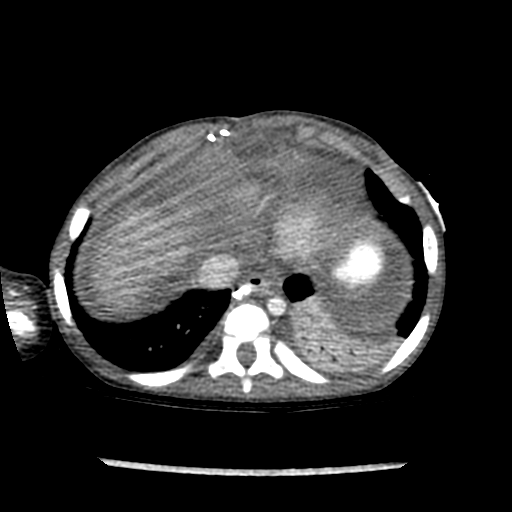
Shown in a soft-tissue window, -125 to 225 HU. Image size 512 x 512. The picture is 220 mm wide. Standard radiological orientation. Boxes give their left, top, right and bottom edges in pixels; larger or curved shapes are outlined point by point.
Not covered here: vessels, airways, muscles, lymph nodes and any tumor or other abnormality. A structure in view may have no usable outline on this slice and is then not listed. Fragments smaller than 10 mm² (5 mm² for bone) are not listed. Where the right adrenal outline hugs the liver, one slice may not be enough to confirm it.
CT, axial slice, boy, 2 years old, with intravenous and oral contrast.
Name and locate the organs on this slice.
Vertebral canal at left=236, top=342, right=256, bottom=367. Right lung at outline (223, 291) (228, 293) (229, 298) (224, 309) (213, 315) (212, 327) (182, 360) (163, 369) (129, 369) (107, 358) (86, 338) (74, 312) (74, 303) (94, 322) (124, 326) (153, 316) (163, 320) (164, 313) (187, 294) with a hole (200, 299) (210, 307) (198, 318) (195, 304). The left lung is at outline (367, 171) (371, 171) (382, 182) (396, 201) (413, 211) (421, 228) (422, 263) (426, 276) (425, 297) (417, 320) (407, 334) (400, 332) (398, 323) (414, 300) (414, 289) (417, 281) (414, 263) (416, 258) (400, 234) (375, 206) (366, 184). The heart is at left=230, top=174, right=267, bottom=201; outline (311, 190) (323, 192) (333, 199) (342, 214) (341, 226) (331, 245) (310, 263) (302, 266) (282, 264) (276, 261) (271, 253) (270, 239) (274, 221) (288, 203). The esophagus is at left=231, top=271, right=270, bottom=299. Liver: outline (156, 193) (175, 198) (201, 219) (203, 230) (197, 256) (186, 271) (150, 300) (129, 309) (110, 309) (96, 298) (91, 289) (88, 278) (90, 254) (101, 233) (114, 219). Stomach at outline (363, 226) (371, 226) (377, 229) (385, 238) (389, 250) (389, 262) (384, 275) (372, 290) (366, 293) (356, 293) (332, 278) (329, 263) (332, 257) (345, 247) (352, 235). Bone: left=8, top=311, right=33, bottom=333; left=54, top=271, right=70, bottom=322; left=70, top=208, right=88, bottom=238; outline (183, 368) (185, 368) (185, 371) (180, 377) (174, 381) (163, 385) (150, 386) (142, 384) (131, 377) (133, 375) (162, 373); outline (243, 304) (256, 306) (265, 314) (268, 324) (266, 328) (258, 333) (258, 336) (268, 339) (270, 357) (281, 368) (281, 376) (275, 377) (265, 371) (255, 374) (248, 373) (257, 356) (252, 340) (242, 341) (236, 348) (235, 355) (244, 369) (243, 375) (240, 376) (231, 371) (226, 371) (212, 376) (209, 372) (209, 367) (220, 358) (224, 348) (223, 339) (229, 334) (224, 329) (227, 316) (232, 310); left=244, top=380, right=250, bottom=391; outline (279, 342) (289, 349) (304, 364) (320, 375) (325, 381) (312, 382) (292, 373) (283, 364) (275, 351) (275, 348); outline (425, 316) (428, 317) (428, 322) (425, 331) (417, 345) (397, 365) (384, 371) (384, 368) (397, 350) (410, 335) (419, 321); left=400, top=196, right=409, bottom=203; left=423, top=227, right=437, bottom=271. Body surface (skin): outline (268, 110) (309, 112) (354, 126) (381, 146) (433, 199) (443, 226) (443, 291) (431, 334) (409, 368) (382, 393) (365, 400) (171, 400) (147, 397) (100, 380) (65, 345) (56, 328) (38, 355) (24, 359) (10, 326) (1, 267) (31, 274) (46, 282) (50, 253) (70, 207) (104, 166) (142, 138) (186, 120) (208, 116) (232, 117).